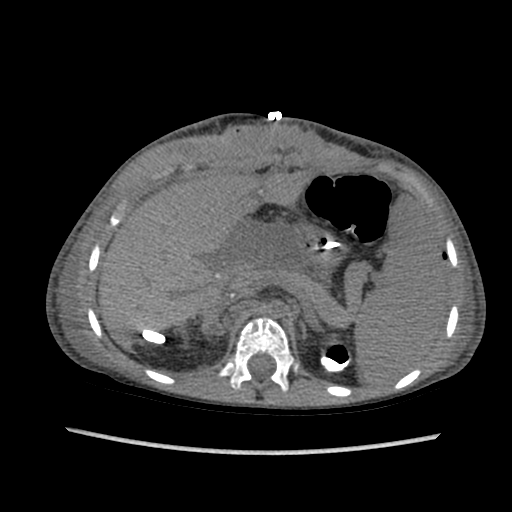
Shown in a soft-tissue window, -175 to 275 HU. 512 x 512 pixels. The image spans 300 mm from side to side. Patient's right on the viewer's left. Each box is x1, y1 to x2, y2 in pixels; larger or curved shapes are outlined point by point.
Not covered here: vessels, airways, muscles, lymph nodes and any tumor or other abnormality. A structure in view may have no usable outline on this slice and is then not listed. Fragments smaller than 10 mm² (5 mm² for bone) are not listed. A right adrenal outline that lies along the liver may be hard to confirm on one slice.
Axial CT image, 8 y, girl.
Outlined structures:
- Liver: outline [301, 171, 308, 175, 292, 203, 260, 203, 243, 214, 218, 245, 195, 253, 209, 271, 210, 279, 201, 303, 191, 315, 164, 327, 144, 327, 129, 343, 113, 340, 99, 304, 100, 274, 113, 238, 139, 205, 163, 188, 193, 178, 223, 173, 289, 174]; 59.6 cm²
- Duodenum: outline [239, 264, 242, 265, 241, 267, 226, 282, 221, 291, 217, 303, 217, 317, 225, 333, 223, 335, 203, 333, 200, 328, 200, 314, 213, 281]; 3.8 cm²
- Pancreas: outline [266, 269, 288, 270, 308, 276, 348, 312, 350, 324, 340, 328, 321, 319, 315, 312, 311, 298, 299, 286, 286, 279, 261, 279, 240, 287, 232, 287, 230, 285, 230, 281, 239, 274, 253, 270]; 7.1 cm²
- Spinal canal: x1=247 y1=354 x2=275 y2=377
- Left adrenal gland: x1=297 y1=319 x2=308 y2=342
- Stomach: x1=298 y1=223 x2=346 y2=267; 4.7 cm²
- Large intestine: outline [356, 173, 370, 174, 385, 180, 393, 195, 385, 232, 379, 240, 368, 245, 358, 242, 349, 233, 318, 218, 304, 203, 304, 190, 316, 176]; x1=322 y1=343 x2=351 y2=371; 18.6 cm²
- Spleen: outline [401, 193, 415, 198, 439, 228, 448, 268, 449, 304, 441, 333, 425, 359, 392, 383, 366, 387, 358, 378, 354, 326, 386, 258, 390, 216]; 42.2 cm²
- Bones: x1=88 y1=311 x2=100 y2=335; x1=89 y1=247 x2=99 y2=269; x1=147 y1=370 x2=172 y2=383; x1=221 y1=362 x2=233 y2=375; outline [259, 319, 269, 319, 276, 323, 285, 335, 288, 355, 292, 358, 285, 375, 285, 389, 272, 379, 277, 368, 277, 363, 274, 356, 266, 349, 257, 350, 247, 359, 246, 367, 250, 378, 243, 380, 238, 387, 233, 387, 231, 384, 236, 371, 235, 358, 242, 331, 249, 323, 253, 323]; x1=328 y1=386 x2=349 y2=396; x1=396 y1=370 x2=419 y2=388; x1=447 y1=307 x2=457 y2=335; x1=448 y1=241 x2=456 y2=265
- Skin surface: outline [232, 112, 247, 112, 270, 120, 301, 118, 372, 140, 404, 154, 435, 181, 465, 229, 485, 295, 483, 333, 471, 358, 460, 371, 428, 387, 380, 403, 319, 411, 275, 411, 205, 405, 130, 387, 79, 365, 62, 350, 48, 323, 46, 290, 56, 257, 82, 213, 108, 179, 141, 148, 189, 124]